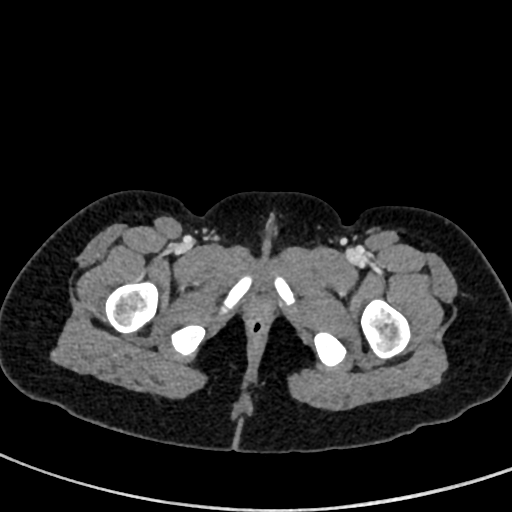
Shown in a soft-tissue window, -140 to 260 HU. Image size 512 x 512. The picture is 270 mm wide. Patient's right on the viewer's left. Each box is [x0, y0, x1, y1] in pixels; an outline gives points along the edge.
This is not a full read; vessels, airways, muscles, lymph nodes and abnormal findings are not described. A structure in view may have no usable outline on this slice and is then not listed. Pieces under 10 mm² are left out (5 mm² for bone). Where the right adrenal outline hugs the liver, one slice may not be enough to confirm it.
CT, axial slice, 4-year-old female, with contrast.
Outlined structures:
- Rectum: [251, 320, 263, 333]
- Right proximal femur: [105, 282, 157, 333]; 6.1 cm²
- Left proximal femur: [360, 299, 410, 358]; 6.1 cm²
- Other bones: [171, 325, 204, 355]; outline 244,277 250,278 251,281 249,287 243,295 229,308 226,306 224,302 232,288; [275, 277, 294, 304]; [314, 332, 345, 366]
- Skin surface: outline 126,190 167,194 195,210 203,210 241,192 293,191 315,196 347,218 377,206 416,207 447,218 474,241 510,290 510,385 489,401 451,421 421,429 384,445 352,451 280,456 207,453 147,443 92,427 55,407 27,398 1,375 1,297 29,258 60,225 95,200